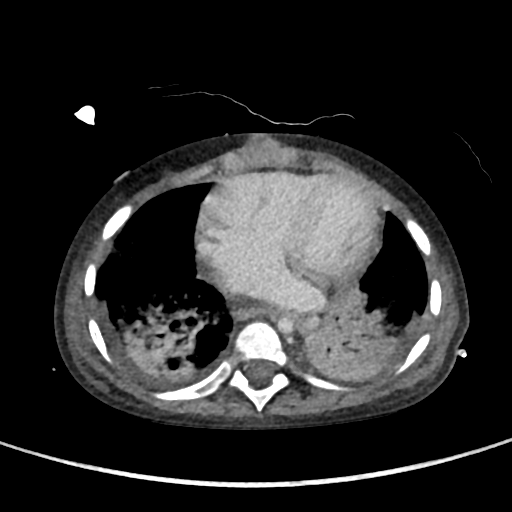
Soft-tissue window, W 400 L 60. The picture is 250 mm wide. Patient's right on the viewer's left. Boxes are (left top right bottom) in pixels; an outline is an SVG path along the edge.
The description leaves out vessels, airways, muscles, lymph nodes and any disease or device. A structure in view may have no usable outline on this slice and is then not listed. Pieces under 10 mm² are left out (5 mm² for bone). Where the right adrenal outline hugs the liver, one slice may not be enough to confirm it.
Transverse CT slice, boy, 2 years old, contrast given.
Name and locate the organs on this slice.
- Right lung: outline M193 184H207L209 188L199 206L193 236L196 276L221 294L232 322L225 347L201 367L190 359L197 335L207 322L201 314L193 309L167 312L160 305H149L132 321L114 324L95 290L98 270L130 217L159 194Z
- Heart: outline M264 171H284L300 176L342 175L365 186L377 199L380 233L375 249L350 283L320 312L293 311L262 299L230 293L206 279L197 267L196 227L200 206L207 194L227 178Z
- Esophagus: (239 308 267 320)
- Vertebral canal: (244 360 273 385)
- Left lung: outline M388 214L401 223L414 243L423 262L427 280V295L422 311L414 310L401 321L392 318L389 303H373L369 294L361 288L363 277L382 248Z
- Bone: (84 265 95 295); (89 320 109 360); (103 207 130 239); outline M224 362H226L229 365L230 372L227 378L221 382L215 390L200 397L190 399L170 400L163 399L157 396V394L176 391L200 382L213 373Z; outline M236 371H239L247 380L248 387L256 391L263 390L269 387L273 383L274 377L278 374H282L286 378L287 383L274 392L259 410L251 399L241 389L230 383Z; (237 323 285 364); (308 377 338 389); outline M425 335L429 336L426 346L409 365L400 371V368L405 363L412 348L418 340Z; (407 221 429 254); (430 281 441 314)
- Body surface (skin): outline M240 132H305L352 146L394 170L435 213L459 263L467 295L468 321L458 359L438 387L424 399L396 413L349 423L293 429H204L166 425L123 413L97 399L72 376L56 342L54 299L66 253L86 215L110 186L139 164L183 144Z